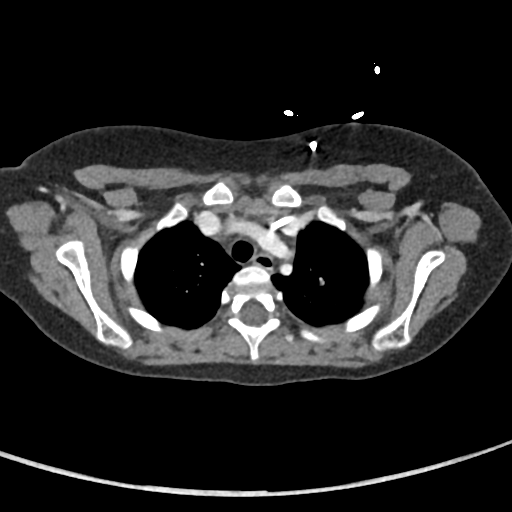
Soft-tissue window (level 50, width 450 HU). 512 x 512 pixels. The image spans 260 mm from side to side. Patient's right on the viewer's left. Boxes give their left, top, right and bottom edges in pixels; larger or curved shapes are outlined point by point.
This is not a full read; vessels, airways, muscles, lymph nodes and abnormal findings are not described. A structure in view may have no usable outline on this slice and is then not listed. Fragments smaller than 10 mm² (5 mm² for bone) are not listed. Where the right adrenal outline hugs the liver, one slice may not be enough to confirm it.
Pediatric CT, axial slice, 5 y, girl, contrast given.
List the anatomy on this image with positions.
Right lung: outline (185, 221) (191, 222) (229, 255) (239, 241) (248, 243) (252, 249) (251, 255) (238, 263) (239, 268) (222, 289) (213, 316) (192, 328) (170, 325) (157, 319) (144, 305) (135, 284) (136, 265) (142, 248) (160, 231). Vertebral canal: left=242, top=299, right=265, bottom=325. Esophagus: left=252, top=254, right=275, bottom=270. Left lung: outline (313, 221) (332, 226) (349, 236) (365, 255) (368, 275) (360, 308) (343, 321) (319, 326) (295, 315) (273, 282) (275, 275) (288, 276) (292, 272) (298, 235). Bone at outline (70, 241) (79, 241) (82, 243) (83, 254) (89, 271) (92, 297) (98, 307) (127, 334) (131, 342) (127, 347) (124, 347) (119, 343) (102, 341) (98, 338) (98, 326) (94, 313) (79, 288) (72, 271) (59, 261) (56, 255) (56, 251) (62, 245); left=121, top=248, right=137, bottom=280; left=130, top=308, right=160, bottom=331; left=157, top=204, right=186, bottom=229; left=203, top=182, right=232, bottom=204; left=222, top=291, right=229, bottom=302; outline (232, 318) (237, 318) (243, 324) (251, 327) (261, 327) (271, 318) (277, 319) (279, 323) (274, 329) (269, 331) (258, 343) (257, 357) (253, 359) (250, 352) (251, 348) (249, 343) (241, 333) (228, 322); outline (262, 291) (269, 294) (272, 297) (272, 301) (274, 304) (274, 308) (272, 311) (266, 309) (264, 305) (254, 296) (251, 296) (246, 300) (236, 313) (232, 311) (231, 306) (234, 297) (237, 294) (255, 294); left=234, top=266, right=268, bottom=285; left=272, top=185, right=301, bottom=206; left=303, top=331, right=318, bottom=340; left=318, top=207, right=345, bottom=229; outline (373, 306) (377, 306) (378, 309) (372, 319) (366, 325) (354, 331) (347, 331) (347, 323) (349, 320); left=368, top=250, right=381, bottom=284; outline (430, 251) (443, 253) (444, 259) (428, 274) (423, 287) (417, 296) (409, 317) (407, 330) (409, 341) (400, 348) (390, 346) (380, 351) (374, 349) (372, 346) (374, 336) (398, 318) (409, 305) (413, 295) (416, 268) (421, 258). The body surface (skin) is at outline (344, 122) (395, 126) (439, 142) (476, 171) (510, 214) (510, 273) (468, 322) (427, 357) (365, 379) (323, 379) (268, 386) (129, 375) (86, 361) (64, 349) (1, 295) (1, 166) (17, 163) (68, 134) (100, 126) (148, 125) (215, 138) (251, 140).